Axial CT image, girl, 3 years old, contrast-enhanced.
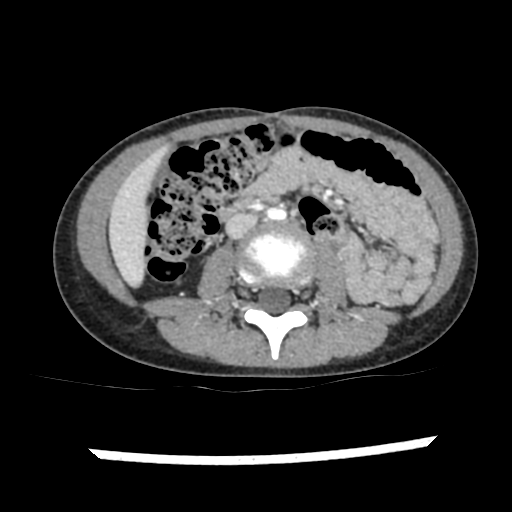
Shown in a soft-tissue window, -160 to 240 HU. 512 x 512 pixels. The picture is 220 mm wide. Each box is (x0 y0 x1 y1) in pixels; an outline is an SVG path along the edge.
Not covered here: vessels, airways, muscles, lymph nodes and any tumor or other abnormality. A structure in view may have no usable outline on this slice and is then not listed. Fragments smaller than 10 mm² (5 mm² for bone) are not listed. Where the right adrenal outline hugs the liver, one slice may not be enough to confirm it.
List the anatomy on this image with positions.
Liver: outline M163 147L165 151L145 191L143 277L140 284L135 287L123 277L114 260L109 237L110 217L116 196L129 174L147 157Z
Small intestine: outline M306 127L344 136L376 138L396 152L416 174L423 199L438 228L439 240L434 250L433 277L414 303L399 306L379 302L361 304L351 298L337 255V251L348 243L350 234L353 232L367 249L375 252H390L396 243L391 237L374 235L358 222L344 198L332 187L309 183L287 191L260 195L222 220V209L248 188L257 176L256 166L277 149L280 133L298 132Z
Large intestine: outline M257 122H268L273 126L276 144L254 166V176L243 191L221 206L219 233L205 251L185 259L188 266L183 276L171 282L154 279L145 266L148 216L145 200L148 191L167 170L171 151L179 144L226 137Z; outline M306 193L313 194L319 198L348 226L349 236L346 242L341 245L327 246L315 241L307 234L296 210V204L299 198Z
Bones: outline M249 309L261 310L272 317H278L290 311H300L307 319L303 324L299 326H294L285 333L279 345L278 356L276 359H274L271 355L270 343L265 333L259 326L254 323L248 322L245 319L244 314Z; outline M265 235H271L275 238L280 237L285 240L290 239L295 243H299L303 247L304 251L299 254V259L296 264L286 275L267 274L262 265L255 260L247 250L249 249L254 253L256 250L250 245L251 243L257 238Z
Skin surface: outline M219 107L256 112L300 107L346 110L393 128L432 155L461 191L471 213L477 239L473 286L452 325L424 349L391 365L312 378L209 377L178 373L129 359L89 334L64 302L54 272V235L68 196L84 173L127 136L174 116Z